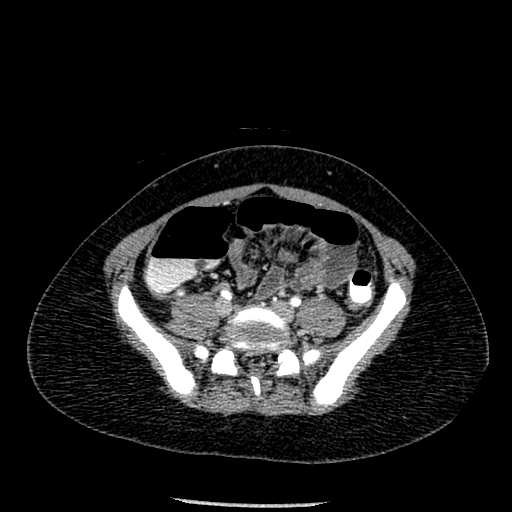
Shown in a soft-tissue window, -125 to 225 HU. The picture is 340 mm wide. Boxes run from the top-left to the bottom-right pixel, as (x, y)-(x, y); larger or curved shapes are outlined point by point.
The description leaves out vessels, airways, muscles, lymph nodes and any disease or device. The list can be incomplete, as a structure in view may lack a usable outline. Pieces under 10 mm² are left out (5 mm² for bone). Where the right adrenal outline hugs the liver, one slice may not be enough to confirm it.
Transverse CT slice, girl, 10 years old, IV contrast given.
Outlined structures:
Small bowel: outline (253, 195) (287, 198) (350, 213) (359, 224) (360, 235) (356, 265) (346, 279) (331, 289) (319, 285) (309, 290) (296, 290) (288, 286) (270, 297) (253, 300) (271, 265) (263, 247) (266, 235) (261, 231) (248, 241) (241, 257) (256, 271) (255, 282) (239, 290) (229, 256) (232, 227) (238, 202)
Large bowel: outline (191, 204) (226, 205) (233, 209) (227, 231) (229, 250) (217, 266) (160, 297) (154, 297) (148, 291) (143, 277) (148, 248) (167, 219); (347, 267)-(374, 310)
Bone: outline (124, 287) (129, 291) (136, 307) (145, 320) (177, 350) (182, 365) (191, 374) (194, 382) (188, 393) (180, 393) (170, 385) (159, 360) (120, 315) (118, 301); (196, 346)-(207, 358); (212, 350)-(236, 375); outline (251, 308) (261, 308) (271, 311) (282, 321) (282, 323) (276, 326) (264, 320) (245, 319) (242, 321) (236, 318) (240, 312); (251, 377)-(260, 394); (278, 350)-(299, 375); (304, 350)-(319, 364); outline (394, 283) (399, 286) (404, 294) (404, 304) (355, 364) (347, 376) (339, 396) (329, 404) (318, 403) (314, 395) (316, 386) (326, 375) (338, 354) (371, 325) (383, 305) (389, 287)
Body surface (skin): outline (257, 144) (310, 148) (337, 156) (363, 169) (401, 201) (457, 266) (483, 318) (489, 353) (485, 368) (467, 399) (438, 431) (395, 451) (343, 463) (301, 465) (241, 457) (190, 455) (141, 445) (89, 429) (54, 408) (38, 390) (26, 356) (30, 323) (46, 288) (82, 241) (139, 190) (169, 170) (212, 152)